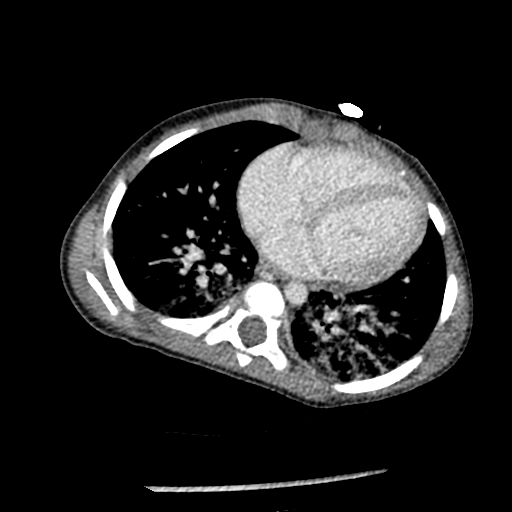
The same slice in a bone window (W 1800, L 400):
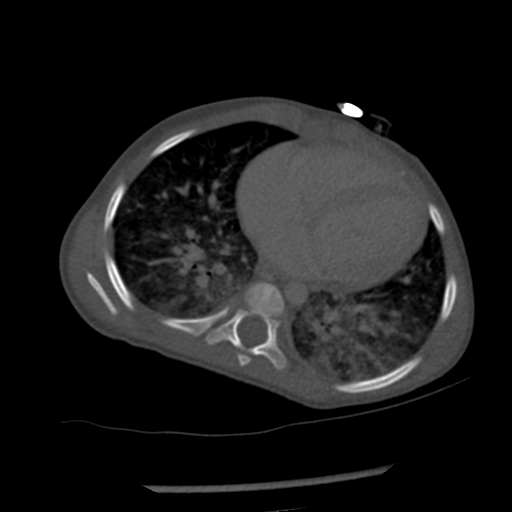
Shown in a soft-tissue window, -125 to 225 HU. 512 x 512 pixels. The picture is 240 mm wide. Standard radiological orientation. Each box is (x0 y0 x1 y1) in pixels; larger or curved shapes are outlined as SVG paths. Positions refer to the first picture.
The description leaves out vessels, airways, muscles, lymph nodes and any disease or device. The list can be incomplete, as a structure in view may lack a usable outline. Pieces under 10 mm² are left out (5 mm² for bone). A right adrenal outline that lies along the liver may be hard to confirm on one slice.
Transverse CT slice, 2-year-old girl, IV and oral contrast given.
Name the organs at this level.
Vertebral canal, right lung, left lung, heart and esophagus.
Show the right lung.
Outline M247 118L282 124L297 134L293 141L278 145L255 159L239 184L237 201L241 221L258 253L253 278L205 315L170 317L144 308L124 283L111 252V225L127 183L149 160L186 138L218 124Z.
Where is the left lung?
Outline M429 223L443 240L447 273L439 317L423 347L390 369L348 381H342L302 359L293 347L290 323L295 310L308 295L318 290L341 295L383 280L416 249Z.
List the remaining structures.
- Vertebral canal: (238 316 266 345)
- Heart: outline M295 142L356 148L393 169L410 184L423 206L426 223L420 240L395 271L369 282L311 281L282 271L260 254L248 236L239 212L238 193L242 176L265 151Z
- Esophagus: (256 263 287 286)
- Bone: outline M87 272L91 273L99 282L111 302L117 309V312L114 315L110 312L103 300L89 283L86 275Z; outline M120 181L124 187V192L115 210L109 227L104 232L103 224L106 208L111 195Z; outline M103 248L106 249L108 255L114 262L117 271L131 296V302L133 306L132 309H129L123 303L109 280L105 260L103 257Z; outline M189 129H193L194 132L160 153L150 156L154 149L164 140L175 134Z; outline M227 306L229 307L227 314L215 320L205 331L198 335H194L179 329L172 328L163 322L165 319L172 318H201L215 314Z; outline M262 282L274 285L283 301L281 313L271 317L279 322L276 328V344L286 362V365L281 369H277L265 356L255 355L249 350L263 343L267 338L266 323L258 314L246 315L238 324L237 334L241 342L240 347L235 346L226 339L213 344H209L205 339L210 331L229 320L239 309L249 311L250 306L246 300V294L249 288Z; (237 354 251 366); outline M414 358H418L420 362L403 377L385 387L355 393L339 391L336 389V386L338 385H345L354 381L371 379L381 376Z; (428 204 445 232); (441 276 457 320)
- Body surface (skin): outline M256 97L290 100L352 114L415 157L434 180L463 245L473 299L472 325L465 348L454 364L436 379L407 393L372 403L335 408L312 407L108 336L89 324L73 305L61 276L62 243L80 208L122 154L151 128L180 112L215 102Z